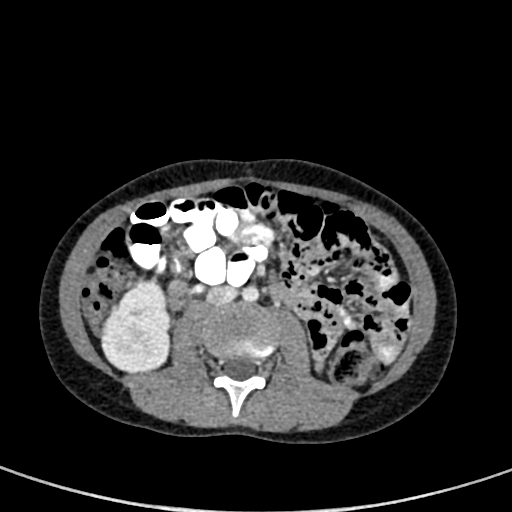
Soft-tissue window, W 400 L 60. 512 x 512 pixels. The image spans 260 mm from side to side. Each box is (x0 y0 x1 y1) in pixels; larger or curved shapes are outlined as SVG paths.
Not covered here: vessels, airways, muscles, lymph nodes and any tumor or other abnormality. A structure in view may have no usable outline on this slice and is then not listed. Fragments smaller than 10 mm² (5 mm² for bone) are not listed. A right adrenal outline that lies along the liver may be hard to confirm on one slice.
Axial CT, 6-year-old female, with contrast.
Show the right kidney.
Outline M142 281L156 284L164 295L169 320L166 330L168 351L164 361L158 366L145 371H128L108 359L102 347L101 334L112 308L127 291Z; about 12.3 cm² on this slice.
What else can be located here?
Large intestine: outline M117 224L125 226L129 253L142 269L144 276L111 306L109 315L101 324L98 339L82 314L80 287L88 260L98 240L107 229Z; (327 330 388 386); about 16.3 cm² on this slice
Small intestine: outline M245 180L337 202L351 208L368 222L374 239L391 254L401 278L412 289L409 335L393 363H383L370 346L366 333L351 328L339 338L325 361L323 371L320 374L314 371L310 340L304 324L266 288L268 272L280 268V254L286 244L281 235L276 238L265 261L257 264L249 281L241 287L226 283L210 285L188 277H157L135 260L128 244V216L140 202L204 195Z; about 74.7 cm² on this slice
Skeleton: outline M219 376H226L239 382L247 380L253 376H259L264 379L265 384L263 387L254 388L246 394L241 403L237 415L234 416L232 414V402L228 391L224 387H217L214 384V380Z; (246 343 272 356)
Outer skin contour: outline M209 159H296L322 164L385 194L427 230L451 274L456 326L445 371L432 393L416 409L383 429L331 443H281L241 435L189 437L159 433L114 420L83 403L63 385L46 354L39 317L42 281L57 244L81 214L125 183L162 166Z